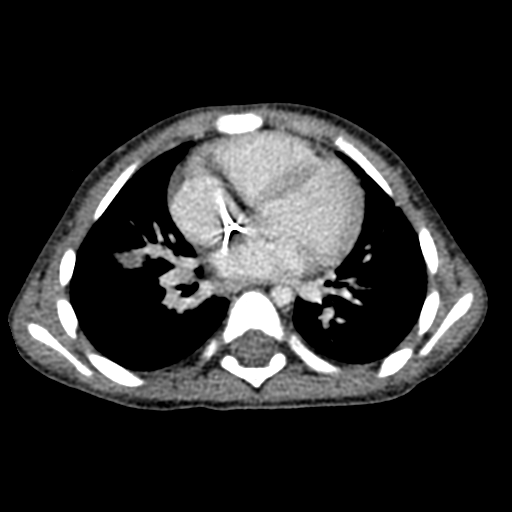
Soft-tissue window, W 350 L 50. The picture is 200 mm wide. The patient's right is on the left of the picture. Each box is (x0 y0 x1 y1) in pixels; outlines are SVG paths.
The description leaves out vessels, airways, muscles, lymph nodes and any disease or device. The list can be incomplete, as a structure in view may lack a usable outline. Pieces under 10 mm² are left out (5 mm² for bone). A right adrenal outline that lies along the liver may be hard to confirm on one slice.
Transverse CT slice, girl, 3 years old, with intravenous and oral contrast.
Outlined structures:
[{"structure": "right lung", "location": ["outline M183 144L188 145L187 149L167 180L165 206L171 221L193 253H178L176 236L171 231L164 234L155 220L151 221L154 240L141 233L142 245L110 253L123 270H139L151 261L164 266L166 269L157 277V284L163 289L159 303L168 311L179 316L196 310L208 300L212 302L219 298L227 301V307L212 332L187 354L153 369H134L99 350L84 331L71 297L76 258L93 226L135 174L159 156Z", "(181 286 194 295)"]},
{"structure": "heart", "location": ["outline M254 131L281 132L311 140L344 161L359 182L363 195L361 225L351 250L332 268L295 278L251 275L202 255L177 227L168 204L167 187L180 161L200 144Z"]},
{"structure": "vertebral canal", "location": ["(236 334 271 364)"]},
{"structure": "esophagus", "location": ["(237 278 266 289)"]},
{"structure": "left lung", "location": ["outline M367 177L400 210L417 237L425 272V294L415 321L386 354L369 361L352 362L324 353L305 338L294 323V310L298 300L318 305L321 310L317 319L325 332L333 324L343 326L348 321L338 314L335 297L361 307L364 302L359 296L371 293L373 288L362 285L355 275L345 276L337 272L362 232L367 194L363 183Z with a hole M367 243L372 245L373 255L369 262L363 264V246Z"]},
{"structure": "bone", "location": ["outline M30 324H35L46 330L90 373L88 375L82 373L61 352L44 342L36 339L28 329V326Z", "(57 301 76 337)", "(59 251 75 284)", "outline M91 356H99L113 362L141 382L137 385L128 386L114 381L101 372L93 364L90 359Z", "outline M132 166L134 167L133 170L126 180L104 210L98 216H96L95 212L109 189L115 181L127 169Z", "(207 345 213 355)", "(218 114 261 133)", "outline M276 354H281L284 357V364L280 369L266 377L257 386H255L243 377H240L232 373L222 365L223 359L227 356H230L237 362L239 366L243 368H265L270 364L271 359Z", "(223 292 282 341)", "outline M292 337H295L305 349L325 362L331 367V369L321 370L310 366L292 346Z", "outline M338 138H341L344 142L350 144L374 167L389 187V192H387L351 156L336 143V140Z", "(380 349 410 376)", "(419 230 438 271)", "(420 292 438 333)", "outline M469 293L472 296L466 311L443 332L426 353H422L421 351L437 332L453 307L462 297Z"]},
{"structure": "body surface (skin)", "location": ["outline M252 102H291L332 112L376 136L405 163L483 284L485 313L467 346L448 365L406 393L379 403L345 407L154 411L95 397L37 371L24 358L14 337L12 306L34 261L88 173L121 144L169 116L202 106Z"]}]